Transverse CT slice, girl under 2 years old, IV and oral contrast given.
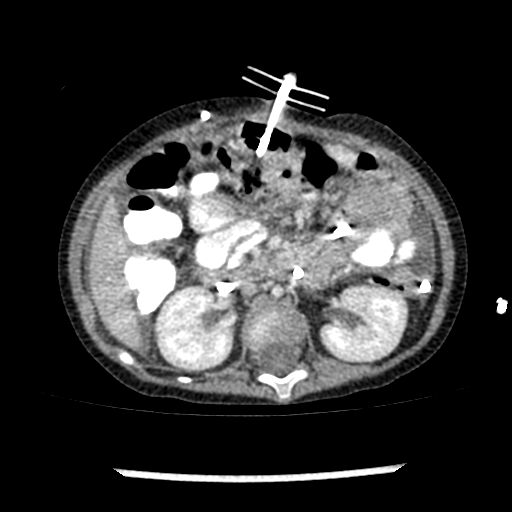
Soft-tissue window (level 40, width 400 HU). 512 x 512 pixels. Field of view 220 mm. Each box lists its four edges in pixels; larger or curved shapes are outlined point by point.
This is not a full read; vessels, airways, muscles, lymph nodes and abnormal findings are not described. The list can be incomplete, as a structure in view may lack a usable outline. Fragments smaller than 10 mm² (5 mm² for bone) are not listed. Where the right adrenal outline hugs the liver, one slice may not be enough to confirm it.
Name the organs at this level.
Spinal canal, liver, stomach, duodenum, small intestine, large intestine, right kidney and left kidney.
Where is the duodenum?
Outline (315, 238) (321, 238) (324, 241) (324, 246) (310, 264) (305, 267) (298, 266) (278, 279) (265, 279) (245, 285) (242, 289) (241, 299) (219, 297) (198, 280) (198, 276) (203, 270) (224, 270) (230, 273) (257, 270) (280, 253).
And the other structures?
- Spinal canal: left=260, top=342, right=296, bottom=375
- Liver: outline (113, 194) (117, 201) (126, 250) (122, 274) (133, 300) (144, 344) (138, 351) (128, 347) (104, 327) (89, 282) (88, 262) (94, 232) (100, 214)
- Stomach: left=234, top=116, right=298, bottom=161
- Small intestine: outline (328, 142) (367, 150) (411, 179) (430, 220) (434, 277) (408, 280) (384, 267) (342, 263) (331, 271) (325, 286) (317, 287) (304, 280) (303, 275) (326, 247) (327, 241) (322, 236) (290, 245) (254, 268) (229, 270) (195, 266) (193, 249) (198, 236) (188, 221) (187, 171) (213, 164) (221, 190) (252, 206) (264, 197) (276, 199) (291, 190) (305, 193) (323, 190) (342, 168) (341, 162) (325, 148)
- Large intestine: outline (202, 132) (230, 140) (237, 155) (248, 163) (297, 158) (303, 139) (311, 137) (338, 161) (339, 171) (322, 188) (291, 188) (277, 196) (263, 195) (253, 203) (247, 203) (222, 182) (214, 162) (186, 169) (183, 172) (184, 192) (180, 199) (158, 195) (159, 201) (176, 211) (183, 220) (182, 232) (167, 253) (176, 266) (175, 287) (150, 316) (139, 319) (123, 271) (128, 249) (122, 226) (126, 214) (123, 204) (126, 185) (121, 170) (130, 158) (159, 142); outline (374, 269) (383, 269) (400, 279) (414, 284) (419, 289) (419, 294) (416, 297) (409, 297) (401, 294) (394, 289) (384, 287) (381, 285) (371, 284) (368, 281) (368, 275)
- Right kidney: outline (189, 286) (200, 286) (213, 294) (212, 302) (202, 314) (202, 324) (206, 330) (232, 313) (235, 314) (232, 345) (228, 356) (217, 365) (199, 371) (183, 369) (168, 362) (160, 351) (155, 334) (156, 319) (165, 302) (173, 294)
- Left kidney: outline (361, 285) (385, 288) (401, 295) (406, 303) (407, 320) (400, 340) (387, 355) (370, 361) (346, 361) (336, 357) (324, 345) (320, 330) (324, 324) (334, 324) (352, 330) (365, 322) (357, 313) (343, 305) (339, 297) (346, 288)
- Bones: left=120, top=353, right=131, bottom=362; left=179, top=378, right=189, bottom=381; left=252, top=316, right=276, bottom=342; outline (296, 370) (303, 370) (306, 373) (306, 375) (293, 384) (289, 391) (289, 394) (286, 397) (281, 397) (272, 385) (258, 379) (262, 374) (265, 373) (275, 376) (277, 378) (284, 378)
- Skin surface: outline (247, 64) (278, 77) (295, 70) (298, 85) (330, 97) (325, 100) (292, 91) (292, 97) (327, 110) (322, 113) (294, 103) (289, 105) (291, 107) (322, 118) (361, 116) (380, 124) (424, 160) (455, 205) (467, 250) (467, 275) (459, 309) (438, 349) (383, 385) (338, 397) (286, 404) (194, 402) (154, 395) (129, 387) (107, 371) (83, 345) (68, 316) (58, 279) (60, 237) (72, 202) (88, 175) (125, 136) (165, 112) (209, 99) (267, 100) (273, 97) (240, 78) (244, 74) (272, 89) (278, 88) (277, 82) (248, 70)